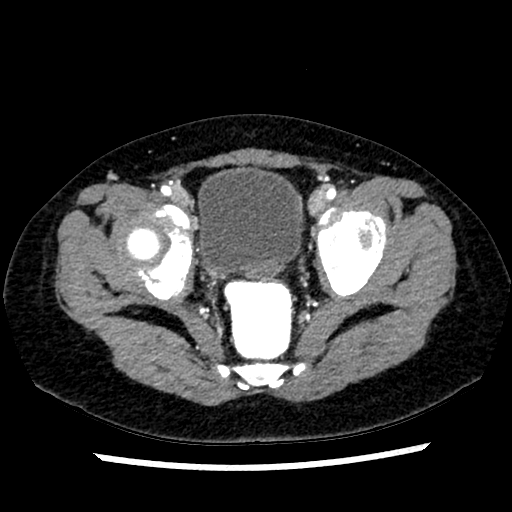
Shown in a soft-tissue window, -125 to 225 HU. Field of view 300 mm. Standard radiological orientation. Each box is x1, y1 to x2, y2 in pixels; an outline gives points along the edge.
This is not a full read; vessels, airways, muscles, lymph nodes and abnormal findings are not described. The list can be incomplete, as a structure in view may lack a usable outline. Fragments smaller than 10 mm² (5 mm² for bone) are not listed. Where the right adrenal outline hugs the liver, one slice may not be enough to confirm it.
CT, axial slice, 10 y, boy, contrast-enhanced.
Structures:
The head of the right femur is at x1=125 y1=228 x2=160 y2=260. Bladder at outline [236, 167, 254, 167, 282, 176, 299, 193, 302, 243, 297, 254, 287, 262, 249, 269, 210, 268, 204, 263, 199, 243, 198, 191, 209, 175]. Rectum at outline [234, 279, 282, 280, 288, 285, 292, 296, 292, 330, 289, 346, 282, 355, 271, 359, 246, 359, 236, 351, 231, 336, 229, 307, 223, 294, 224, 285]. The remaining bones are at outline [166, 205, 173, 205, 179, 208, 187, 216, 189, 226, 183, 234, 190, 243, 191, 260, 181, 290, 167, 299, 161, 299, 149, 291, 145, 284, 146, 281, 138, 272, 146, 267, 152, 269, 157, 267, 170, 249, 172, 241, 168, 234, 172, 230, 173, 221, 167, 214, 159, 217, 155, 214]; x1=218 y1=365 x2=229 y2=377; x1=234 y1=364 x2=287 y2=387; x1=293 y1=364 x2=304 y2=375; outline [350, 211, 368, 212, 374, 217, 379, 217, 384, 224, 385, 241, 382, 256, 366, 282, 357, 291, 343, 296, 336, 293, 330, 285, 319, 254, 318, 235, 321, 230, 339, 221, 344, 212]; x1=320 y1=208 x2=334 y2=224. The body surface (skin) is at outline [231, 114, 276, 114, 302, 118, 387, 146, 434, 175, 477, 215, 510, 271, 510, 298, 487, 363, 474, 382, 441, 405, 390, 427, 341, 439, 272, 445, 190, 445, 144, 437, 67, 406, 36, 384, 16, 343, 1, 296, 1, 284, 12, 253, 28, 222, 74, 176, 109, 151, 167, 128].